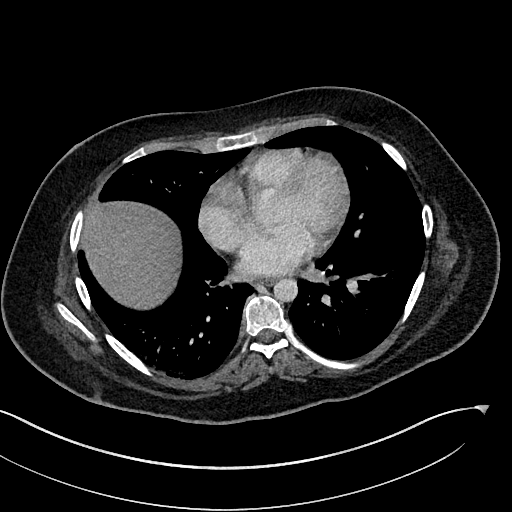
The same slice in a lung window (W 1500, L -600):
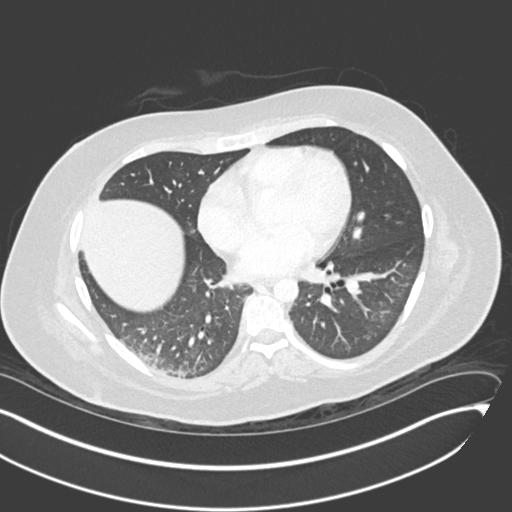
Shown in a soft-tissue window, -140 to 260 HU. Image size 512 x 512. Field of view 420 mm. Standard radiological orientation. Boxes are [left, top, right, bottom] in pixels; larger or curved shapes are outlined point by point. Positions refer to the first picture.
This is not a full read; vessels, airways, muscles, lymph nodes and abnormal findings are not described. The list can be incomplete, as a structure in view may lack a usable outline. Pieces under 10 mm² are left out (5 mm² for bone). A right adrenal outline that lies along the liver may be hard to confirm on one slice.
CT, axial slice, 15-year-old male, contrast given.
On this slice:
| Organ or tissue | Where |
|---|---|
| Right lung | outline 241,148 247,148 249,152 209,187 199,208 197,226 204,239 227,264 227,274 221,283 246,283 253,292 243,305 237,340 222,364 201,377 173,377 145,363 100,319 80,275 78,254 83,253 97,282 118,303 135,310 149,310 160,305 173,292 181,272 180,230 165,213 151,205 130,200 101,201 100,191 119,167 153,152 174,149 209,154 |
| Liver | outline 110,201 132,201 156,208 173,222 179,232 182,248 179,275 169,295 154,307 135,309 119,302 101,285 87,260 82,244 86,217 95,204 |
| Heart | outline 259,148 311,148 333,157 347,182 349,208 334,239 318,257 290,274 246,278 231,268 232,262 227,254 206,242 199,228 198,216 210,187 |
| Spinal canal | [257, 328, 277, 342] |
| Esophagus | [264, 278, 275, 286] |
| Left lung | outline 316,126 341,126 378,144 405,173 421,207 425,238 423,258 403,310 391,330 374,347 348,359 333,359 315,351 298,334 288,314 298,296 301,280 329,286 340,279 330,261 323,268 318,267 317,262 339,236 352,200 344,167 332,151 311,145 268,146 279,136 with a hole 361,211 364,216 359,220 357,215 with a hole 357,227 362,232 355,238 353,231 with a hole 368,271 389,273 384,278 373,278 368,282 361,280 358,283 360,293 354,298 343,279 with a hole 323,293 332,298 335,312 319,300 |
| Bones | outline 60,304 65,307 81,323 92,335 93,338 89,337 76,324 67,320 62,315 58,308; [70, 212, 82, 250]; outline 76,278 79,278 82,281 87,290 87,294 89,297 89,308 86,307 78,293 75,283; outline 106,335 113,337 132,353 142,363 149,374 144,373 125,360 110,345 106,338; [124, 150, 145, 161]; outline 252,130 256,133 257,142 236,148 223,149 220,151 216,148 216,143 219,138 228,136 240,136 247,134; outline 261,296 268,296 279,304 283,319 290,326 293,337 306,349 325,360 354,365 347,368 337,368 315,360 299,347 295,346 285,330 278,331 271,327 263,327 255,335 252,335 247,331 248,323 245,308 251,299; outline 281,339 285,339 288,344 286,346 276,349 270,357 267,357 261,351 250,349 250,346 253,343 270,345 278,342; outline 383,144 388,144 397,151 405,164 404,168 386,151; outline 421,273 423,273 424,275 421,288 411,310 404,319 406,304 412,291 412,288; [422, 206, 432, 236] |
| Skin surface | outline 316,86 365,90 404,107 432,132 483,199 499,241 499,274 483,320 464,343 446,355 356,397 320,403 276,417 221,425 189,423 94,403 57,384 23,356 1,321 1,279 38,188 52,167 71,148 105,128 139,116 214,110 |